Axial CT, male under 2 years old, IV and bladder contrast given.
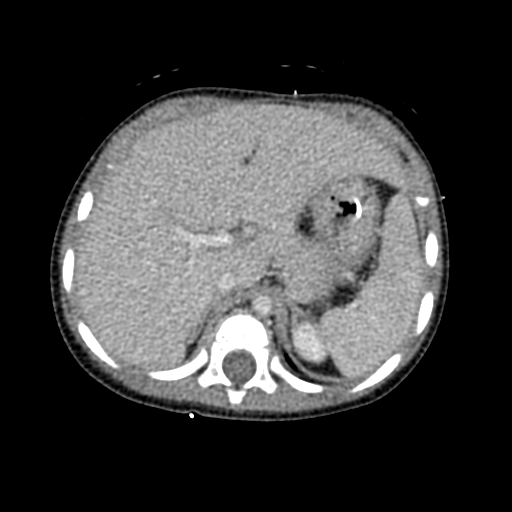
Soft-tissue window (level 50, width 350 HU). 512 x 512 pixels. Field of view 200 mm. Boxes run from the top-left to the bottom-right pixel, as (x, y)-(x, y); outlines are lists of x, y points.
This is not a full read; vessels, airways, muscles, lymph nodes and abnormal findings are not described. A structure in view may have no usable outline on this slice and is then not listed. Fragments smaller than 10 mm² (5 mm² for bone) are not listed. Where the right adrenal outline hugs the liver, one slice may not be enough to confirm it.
Anatomy:
Vertebral canal at (222, 348)-(256, 383). The liver is at outline (239, 103) (299, 106) (325, 112) (356, 125) (395, 156) (405, 174) (406, 188) (401, 190) (375, 177) (352, 171) (336, 172) (307, 199) (297, 226) (272, 256) (259, 281) (244, 288) (229, 270) (219, 277) (211, 300) (187, 334) (185, 355) (180, 363) (164, 369) (127, 363) (112, 354) (96, 337) (82, 315) (76, 296) (76, 252) (95, 199) (117, 162) (144, 132) (163, 122). The spleen is at outline (401, 192) (411, 205) (421, 252) (419, 301) (407, 332) (392, 353) (369, 371) (347, 377) (330, 354) (320, 316) (331, 308) (349, 303) (376, 269) (384, 210) (390, 198). The stomach is at outline (339, 172) (364, 177) (374, 188) (381, 205) (373, 252) (367, 262) (356, 271) (347, 269) (321, 244) (314, 231) (308, 205) (311, 196). The pancreas is at outline (298, 232) (314, 238) (349, 275) (347, 284) (315, 304) (301, 303) (292, 298) (280, 284) (272, 269) (272, 262) (278, 251) (289, 238). The right adrenal is at outline (208, 307) (210, 307) (210, 310) (207, 314) (198, 337) (192, 343) (188, 343) (188, 338) (194, 325). Left adrenal at (285, 297)-(308, 327). The left kidney is at (292, 322)-(329, 364). Bone: (63, 250)-(74, 290); (78, 192)-(92, 220); outline (80, 323) (82, 323) (88, 328) (104, 352) (115, 364) (115, 367) (103, 360) (88, 346) (79, 332) (78, 326); outline (203, 349) (207, 354) (206, 361) (188, 375) (175, 380) (158, 379) (151, 375) (152, 372) (179, 368) (192, 361); outline (239, 314) (254, 318) (263, 326) (266, 332) (268, 342) (264, 347) (268, 351) (267, 372) (276, 386) (269, 393) (259, 386) (244, 387) (256, 373) (257, 365) (253, 354) (243, 347) (230, 350) (221, 361) (221, 369) (229, 380) (229, 385) (212, 383) (204, 387) (198, 381) (210, 364) (212, 345) (216, 341) (216, 334) (220, 326) (229, 317); (228, 390)-(244, 403); outline (274, 357) (277, 357) (280, 365) (287, 372) (300, 380) (320, 386) (321, 390) (316, 392) (304, 392) (292, 386) (279, 373) (271, 368) (270, 366) (272, 359); outline (396, 354) (398, 354) (400, 357) (399, 361) (397, 365) (386, 376) (372, 385) (353, 391) (358, 385) (370, 377) (386, 361); (417, 292)-(433, 332); (425, 233)-(438, 265). The body surface (skin) is at outline (188, 87) (333, 91) (364, 96) (393, 111) (415, 135) (434, 172) (442, 198) (448, 235) (448, 281) (442, 313) (426, 351) (410, 373) (387, 394) (349, 410) (295, 420) (199, 417) (143, 405) (116, 394) (91, 377) (67, 347) (53, 307) (51, 251) (69, 192) (93, 152) (118, 123) (146, 101).